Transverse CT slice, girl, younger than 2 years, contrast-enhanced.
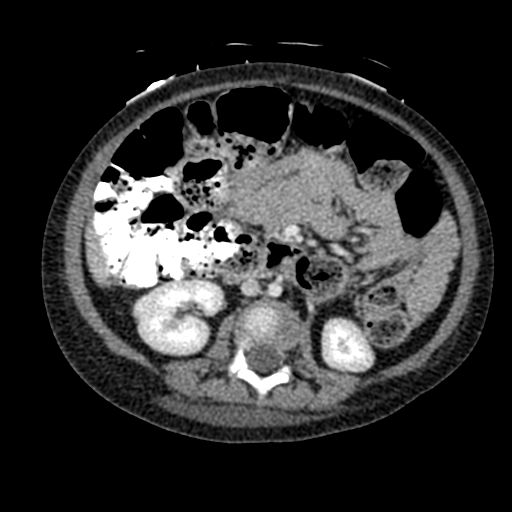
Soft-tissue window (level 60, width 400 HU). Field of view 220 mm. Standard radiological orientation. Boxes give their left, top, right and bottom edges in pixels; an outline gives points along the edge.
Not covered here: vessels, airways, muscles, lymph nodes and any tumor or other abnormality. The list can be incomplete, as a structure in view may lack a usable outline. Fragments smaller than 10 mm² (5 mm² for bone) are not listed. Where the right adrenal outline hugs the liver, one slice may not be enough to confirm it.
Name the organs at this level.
Liver, large intestine, right kidney, small intestine, duodenum and left kidney.
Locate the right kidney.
Outline (191, 279) (217, 284) (225, 296) (226, 306) (207, 316) (202, 306) (193, 299) (177, 304) (172, 310) (173, 317) (181, 320) (187, 315) (205, 321) (209, 326) (207, 340) (192, 355) (174, 355) (158, 351) (141, 337) (134, 320) (134, 306) (143, 295) (159, 286); about 8.8 cm² on this slice.
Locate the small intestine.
Outline (302, 146) (347, 168) (360, 191) (388, 200) (399, 232) (408, 242) (420, 244) (429, 240) (446, 211) (450, 213) (457, 232) (457, 257) (436, 308) (416, 327) (412, 326) (410, 311) (396, 276) (409, 260) (403, 258) (372, 269) (359, 269) (357, 264) (367, 253) (368, 240) (381, 225) (367, 221) (340, 192) (330, 197) (331, 207) (338, 215) (344, 216) (348, 224) (347, 232) (338, 238) (321, 235) (306, 222) (284, 224) (278, 231) (279, 237) (264, 235) (260, 224) (245, 223) (236, 217) (219, 214) (231, 192) (229, 167) (244, 174) (293, 156); about 26.7 cm² on this slice.
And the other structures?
- Liver: outline (86, 225) (88, 225) (91, 230) (101, 260) (105, 277) (105, 282) (102, 287) (95, 281) (88, 266) (85, 245); about 1.3 cm² on this slice
- Large intestine: outline (261, 84) (283, 86) (296, 98) (325, 101) (352, 114) (381, 116) (421, 142) (427, 148) (426, 163) (445, 197) (443, 215) (434, 231) (423, 241) (407, 239) (389, 198) (366, 191) (347, 165) (288, 131) (281, 152) (269, 163) (245, 171) (238, 171) (226, 163) (229, 189) (226, 201) (216, 215) (237, 221) (261, 243) (257, 261) (244, 279) (227, 284) (215, 274) (210, 278) (192, 276) (164, 283) (158, 281) (146, 287) (111, 284) (92, 225) (92, 195) (113, 151) (143, 119) (159, 108) (174, 104) (183, 107) (199, 98) (208, 99) (212, 105) (220, 92); outline (305, 253) (310, 257) (339, 258) (347, 268) (347, 282) (345, 288) (339, 293) (321, 296) (310, 296) (299, 289) (293, 280) (293, 267); outline (388, 277) (395, 278) (399, 285) (400, 296) (405, 303) (410, 330) (400, 343) (390, 348) (383, 348) (375, 345) (364, 329) (363, 297) (371, 287); about 79.2 cm² on this slice
- Duodenum: outline (267, 238) (290, 242) (303, 249) (303, 252) (291, 263) (291, 275) (289, 278) (254, 277) (252, 275) (260, 261) (262, 255) (262, 247) (264, 245) (264, 241); about 2.6 cm² on this slice
- Left kidney: outline (336, 317) (354, 321) (375, 352) (375, 360) (367, 369) (360, 372) (345, 371) (329, 367) (324, 362) (321, 349) (323, 327) (329, 319); about 4.3 cm² on this slice
- Skeleton: outline (240, 349) (245, 359) (247, 368) (260, 379) (267, 378) (277, 373) (284, 367) (286, 367) (288, 369) (287, 381) (277, 383) (264, 393) (261, 393) (247, 380) (239, 377) (236, 371) (232, 372) (230, 370) (230, 367) (234, 362); outline (265, 310) (273, 311) (277, 317) (276, 323) (271, 326) (274, 329) (272, 330) (273, 332) (271, 335) (268, 332) (262, 337) (259, 337) (257, 335) (254, 336) (249, 326) (258, 314) (258, 312) (263, 312)
- Outer skin contour: outline (240, 62) (302, 63) (371, 80) (415, 110) (445, 137) (464, 161) (481, 194) (494, 250) (492, 292) (481, 333) (464, 361) (445, 379) (373, 423) (292, 442) (226, 443) (189, 437) (139, 419) (99, 395) (69, 364) (52, 332) (42, 292) (42, 242) (52, 202) (76, 157) (123, 106) (152, 84) (177, 74)